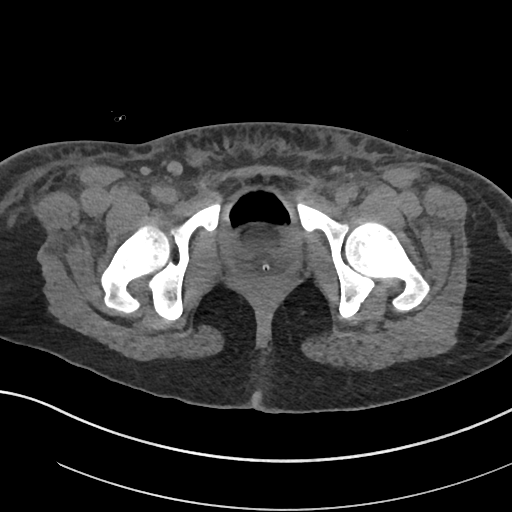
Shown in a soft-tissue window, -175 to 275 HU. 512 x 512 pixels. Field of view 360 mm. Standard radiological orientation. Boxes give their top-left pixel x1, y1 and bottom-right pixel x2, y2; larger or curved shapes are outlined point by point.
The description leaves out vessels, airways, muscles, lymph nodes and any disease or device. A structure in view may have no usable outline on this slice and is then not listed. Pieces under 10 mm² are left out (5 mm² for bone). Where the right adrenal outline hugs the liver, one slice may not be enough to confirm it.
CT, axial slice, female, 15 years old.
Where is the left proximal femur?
Outline [367, 221, 379, 222, 396, 235, 407, 256, 428, 283, 430, 290, 417, 307, 409, 311, 400, 311, 393, 306, 392, 300, 404, 289, 403, 280, 366, 276, 352, 268, 346, 260, 346, 239, 355, 227].
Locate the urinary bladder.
Outline [253, 184, 278, 188, 288, 198, 297, 216, 305, 259, 301, 270, 289, 279, 273, 282, 239, 279, 226, 269, 222, 261, 219, 231, 226, 203, 236, 191].
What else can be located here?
- Right proximal femur: outline [144, 225, 152, 225, 165, 232, 170, 243, 170, 256, 159, 271, 136, 277, 128, 282, 126, 286, 128, 293, 140, 304, 134, 312, 122, 313, 105, 306, 101, 277, 120, 245]
- Uterus and cervix: x1=245 y1=283 x2=283 y2=300
- Rectum: x1=255 y1=302 x2=275 y2=314
- Other bones: outline [214, 204, 219, 205, 217, 225, 210, 231, 199, 225, 189, 236, 187, 244, 188, 262, 181, 283, 182, 312, 174, 320, 168, 320, 156, 311, 149, 283, 155, 274, 168, 263, 171, 262, 177, 265, 180, 260, 178, 246, 172, 230, 181, 227, 200, 210]; outline [300, 203, 320, 211, 338, 224, 347, 226, 340, 248, 342, 261, 356, 272, 368, 277, 374, 284, 360, 303, 356, 312, 349, 317, 343, 317, 339, 311, 341, 297, 340, 279, 332, 258, 327, 236, 319, 228, 314, 228, 311, 231, 304, 228, 297, 207]
- Outer skin contour: outline [231, 122, 294, 122, 354, 130, 468, 168, 509, 194, 511, 356, 456, 383, 396, 403, 356, 411, 268, 413, 255, 409, 202, 407, 152, 395, 115, 383, 40, 349, 0, 338, 1, 160, 51, 142, 103, 140, 134, 145, 182, 130]